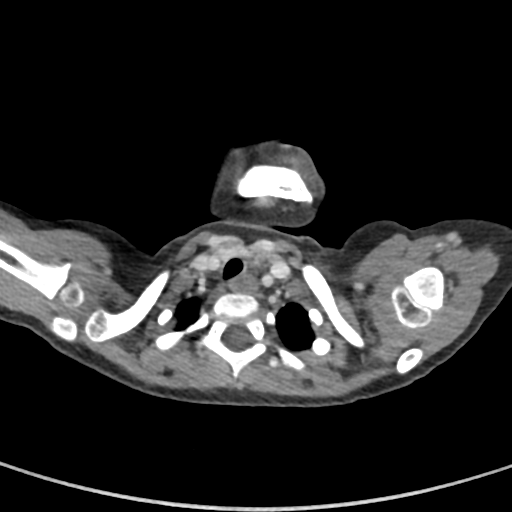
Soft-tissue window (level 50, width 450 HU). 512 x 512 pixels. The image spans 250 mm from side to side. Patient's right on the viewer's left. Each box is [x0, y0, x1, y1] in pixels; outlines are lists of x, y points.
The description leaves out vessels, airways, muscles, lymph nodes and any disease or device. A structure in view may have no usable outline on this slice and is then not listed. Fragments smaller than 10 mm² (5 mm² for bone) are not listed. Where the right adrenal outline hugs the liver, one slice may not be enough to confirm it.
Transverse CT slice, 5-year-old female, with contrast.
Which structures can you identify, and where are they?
Right lung: [176, 300, 197, 327]
Spinal canal: [222, 324, 251, 351]
Esophagus: [229, 275, 257, 292]
Left lung: [276, 304, 313, 349]
Bones: outline 1,241 19,250 42,265 67,265 69,267 64,282 52,297 46,296 27,282 1,267; [53, 318, 75, 339]; [59, 281, 85, 307]; outline 161,274 166,274 167,277 161,291 146,314 133,327 101,341 96,341 85,335 83,331 84,327 92,312 97,309 104,310 110,314 124,312 138,300 144,291; outline 204,315 207,317 207,322 202,327 197,328 190,333 184,334 174,344 166,349 162,349 157,345 157,340 161,336 171,332 181,332 191,327; [158, 310, 171, 324]; outline 219,321 225,324 225,327 220,336 220,341 230,351 243,352 253,347 258,342 260,342 264,346 263,351 259,355 245,364 236,373 234,372 232,366 225,359 205,345 203,342 204,338 210,331 212,326; [214, 294, 256, 317]; [238, 166, 311, 201]; [248, 320, 263, 340]; [268, 314, 273, 323]; [281, 351, 302, 369]; outline 306,266 313,267 323,277 329,287 340,315 360,337 362,342 360,345 355,345 351,343 335,327 304,277 303,270; [309, 309, 321, 324]; [313, 338, 329, 355]; [392, 268, 443, 328]; [397, 349, 421, 372]
Skin surface: outline 264,140 288,142 312,159 323,180 324,196 310,229 317,239 327,244 338,243 358,228 377,221 423,226 470,218 510,225 510,294 460,349 426,375 388,393 326,407 215,405 149,395 78,363 22,327 1,322 1,202 43,218 95,222 140,248 154,249 205,219 214,173 228,150